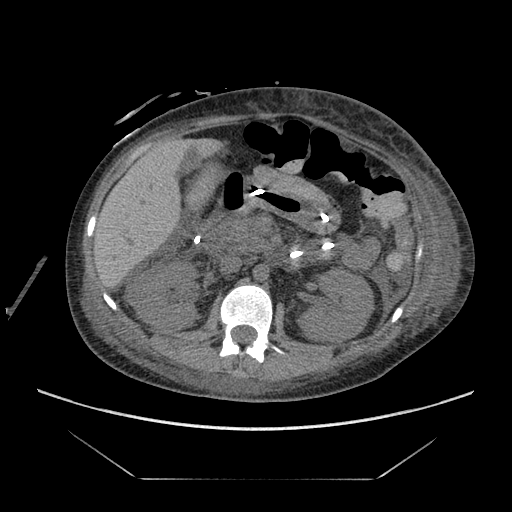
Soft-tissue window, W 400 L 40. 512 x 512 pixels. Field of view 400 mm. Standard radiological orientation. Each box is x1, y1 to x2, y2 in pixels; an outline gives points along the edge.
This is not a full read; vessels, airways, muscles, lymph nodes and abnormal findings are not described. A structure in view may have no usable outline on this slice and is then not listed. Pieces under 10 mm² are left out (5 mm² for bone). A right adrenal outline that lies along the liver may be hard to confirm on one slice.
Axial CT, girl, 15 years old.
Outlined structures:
Liver: outline [196, 139, 216, 140, 223, 146, 217, 153, 205, 157, 192, 144, 179, 162, 175, 177, 180, 210, 174, 228, 115, 285, 104, 286, 96, 268, 94, 244, 107, 198, 128, 171, 151, 151, 169, 142]; outline [256, 165, 263, 165, 285, 172, 317, 186, 325, 193, 326, 201, 313, 201, 299, 195, 271, 187, 261, 182, 252, 174, 252, 169]
Right kidney: outline [169, 260, 190, 262, 198, 271, 195, 280, 197, 322, 189, 327, 175, 330, 159, 329, 143, 322, 136, 316, 125, 295, 126, 284, 133, 276, 152, 265]
Gallbladder: outline [193, 146, 196, 148, 200, 157, 200, 163, 189, 173, 183, 174, 179, 171, 180, 165, 189, 149]
Large intestine: outline [213, 158, 220, 158, 227, 167, 227, 171, 219, 180, 203, 213, 200, 215, 194, 215, 188, 210, 184, 203, 184, 193, 191, 177, 196, 170, 205, 162]; outline [274, 117, 299, 118, 332, 130, 403, 180, 407, 188, 408, 217, 414, 233, 413, 250, 406, 265, 396, 272, 386, 266, 386, 256, 395, 247, 394, 230, 384, 228, 379, 221, 362, 212, 356, 187, 315, 183, 262, 163, 251, 155, 240, 139, 242, 126, 252, 120]
Duodenum: outline [233, 169, 240, 170, 244, 175, 245, 207, 241, 213, 221, 226, 216, 234, 231, 242, 258, 246, 282, 246, 331, 237, 340, 243, 341, 253, 332, 259, 285, 270, 255, 259, 214, 253, 205, 246, 196, 248, 193, 243, 194, 234, 214, 210, 224, 177]
Pancreas: x1=222 y1=214 x2=274 y2=242
Spinal canal: x1=231 y1=325 x2=255 y2=343
Stomach: outline [246, 176, 250, 176, 266, 186, 298, 198, 316, 204, 330, 204, 339, 214, 339, 225, 330, 233, 315, 233, 304, 229, 285, 217, 251, 204, 246, 196]
Left kidney: outline [331, 268, 341, 268, 361, 276, 367, 281, 373, 293, 373, 308, 366, 324, 355, 336, 340, 343, 309, 340, 302, 334, 296, 322, 297, 316, 304, 309, 324, 296, 318, 285, 318, 277]
Small intestine: x1=338 y1=233 x2=380 y2=271
Bones: x1=88 y1=218 x2=95 y2=234; x1=104 y1=296 x2=115 y2=307; outline [241, 286, 260, 288, 268, 296, 271, 305, 271, 320, 267, 332, 266, 347, 261, 361, 247, 352, 257, 337, 256, 330, 247, 323, 240, 323, 229, 332, 232, 341, 237, 346, 237, 352, 229, 355, 221, 354, 226, 335, 226, 324, 221, 316, 222, 304, 233, 290]; x1=392 y1=309 x2=401 y2=320
Skin surface: outline [273, 85, 323, 90, 362, 102, 393, 120, 423, 149, 454, 193, 471, 234, 473, 277, 462, 306, 438, 334, 383, 375, 358, 387, 324, 397, 283, 403, 229, 401, 184, 395, 125, 375, 104, 362, 86, 344, 68, 302, 66, 242, 74, 209, 86, 183, 115, 144, 164, 112, 204, 94, 218, 95]